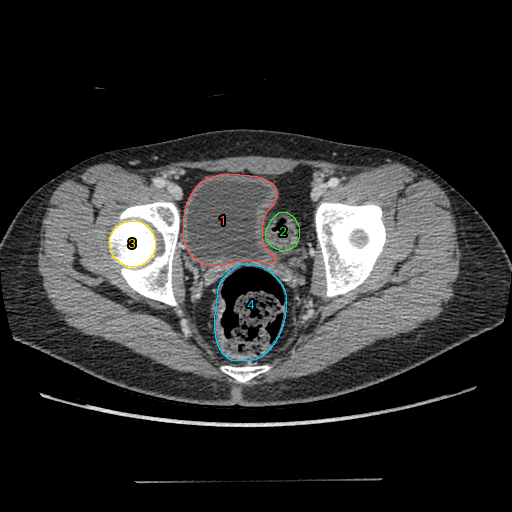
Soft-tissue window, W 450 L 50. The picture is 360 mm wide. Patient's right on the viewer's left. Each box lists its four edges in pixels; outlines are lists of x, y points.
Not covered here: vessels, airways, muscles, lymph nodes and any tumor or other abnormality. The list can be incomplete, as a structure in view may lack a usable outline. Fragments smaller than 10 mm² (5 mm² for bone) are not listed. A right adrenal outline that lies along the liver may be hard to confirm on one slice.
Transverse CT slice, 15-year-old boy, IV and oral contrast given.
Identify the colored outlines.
1: urinary bladder
2: large intestine
3: right femoral head
4: rectum
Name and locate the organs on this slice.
Right femoral head: left=108, top=221, right=155, bottom=267
Urinary bladder: outline (220, 174) (257, 176) (275, 186) (277, 196) (262, 225) (262, 240) (276, 258) (274, 262) (242, 260) (205, 265) (187, 250) (183, 239) (183, 216) (188, 198) (201, 181)
Rectum: outline (244, 263) (266, 268) (281, 282) (286, 294) (286, 311) (279, 336) (265, 354) (251, 360) (231, 360) (221, 352) (215, 338) (217, 289) (221, 279) (230, 270)
Large intestine: left=265, top=212, right=299, bottom=251
Other bones: left=113, top=259, right=118, bottom=264; outline (158, 201) (171, 203) (179, 218) (177, 238) (171, 261) (171, 287) (175, 305) (152, 299) (136, 291) (128, 284) (121, 273) (122, 268) (118, 265) (120, 263) (138, 270) (150, 265) (157, 257) (164, 254) (166, 250) (164, 236) (150, 221) (139, 216) (120, 218) (121, 214) (129, 207); left=222, top=366, right=268, bottom=382; outline (323, 203) (376, 205) (382, 212) (381, 220) (386, 233) (382, 250) (369, 275) (353, 289) (333, 296) (327, 294) (326, 270) (315, 219) (318, 208) with a hole (354, 226) (362, 227) (370, 235) (370, 242) (362, 250) (352, 248) (347, 242) (347, 231)
Outer skin contour: outline (239, 129) (288, 132) (390, 150) (433, 171) (471, 204) (510, 255) (510, 295) (499, 323) (455, 349) (375, 387) (320, 403) (264, 409) (194, 407) (137, 395) (95, 379) (16, 338) (1, 295) (0, 241) (18, 211) (39, 188) (98, 154) (205, 132)